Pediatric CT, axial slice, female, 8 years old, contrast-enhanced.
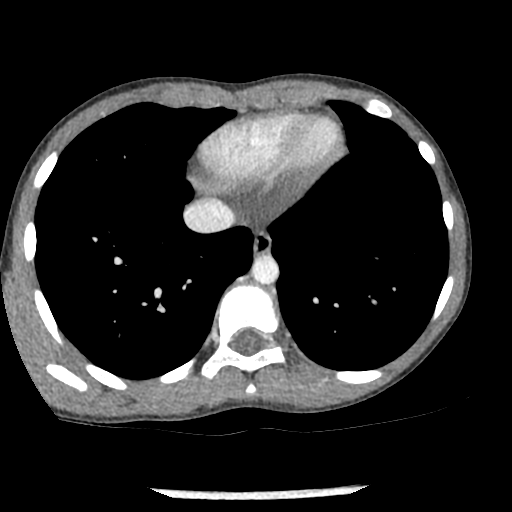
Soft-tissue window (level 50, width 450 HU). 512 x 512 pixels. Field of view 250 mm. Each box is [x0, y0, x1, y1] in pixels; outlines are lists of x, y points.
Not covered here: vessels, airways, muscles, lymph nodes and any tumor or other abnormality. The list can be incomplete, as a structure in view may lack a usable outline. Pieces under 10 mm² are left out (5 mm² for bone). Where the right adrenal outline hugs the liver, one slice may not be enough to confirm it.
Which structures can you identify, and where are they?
- Spinal canal: [234, 331, 263, 355]
- Right lung: outline 143,102 176,110 224,108 234,112 232,117 208,131 185,160 183,179 191,187 192,195 181,209 181,218 185,226 196,234 215,234 241,226 251,233 253,240 249,268 221,292 209,330 194,354 164,373 137,379 117,375 97,365 57,323 36,270 36,207 60,155 79,134 99,120 with a hole 115,255 118,255 127,265 115,266 113,264 with a hole 157,285 164,291 159,300 154,300 153,289 with a hole 159,300 166,309 164,314 155,310
- Left lung: outline 335,100 354,104 373,116 384,118 406,134 435,177 441,197 441,217 447,232 447,273 429,320 402,353 371,369 333,369 310,358 300,348 284,320 276,287 280,265 272,254 271,226 302,200 309,198 312,190 350,154 346,129 330,104
- Heart: outline 277,111 309,112 330,117 342,135 339,155 326,165 284,173 268,189 202,195 188,177 192,157 202,142 229,122
- Esophagus: [254, 231, 269, 255]
- Bones: [23, 222, 35, 260]; [34, 152, 56, 187]; outline 36,290 38,290 41,293 49,308 55,322 61,343 59,343 48,331 37,310 34,299 34,293; outline 48,364 55,364 64,367 82,380 87,387 83,391 80,391 77,388 64,383 47,371 46,366; outline 87,365 92,365 100,368 119,378 125,384 125,388 116,389 98,381 88,372 86,369; [160, 361, 192, 383]; outline 243,285 257,286 268,294 277,327 274,331 267,332 266,336 261,330 252,326 240,328 232,334 227,346 247,357 264,349 279,347 284,360 252,370 225,365 211,378 206,377 202,374 202,368 220,344 218,318 222,300 233,288; [337, 370, 381, 384]; [367, 99, 391, 117]; [419, 141, 434, 163]; [434, 276, 453, 318]; [443, 201, 453, 229]
- Skin surface: outline 283,74 323,74 376,88 401,105 433,140 457,187 469,225 469,284 454,321 433,348 396,382 371,397 336,409 291,413 239,408 183,421 138,421 113,425 89,425 63,418 48,404 32,379 1,302 1,230 20,176 33,152 48,132 70,112 94,96 122,84 157,77 247,82